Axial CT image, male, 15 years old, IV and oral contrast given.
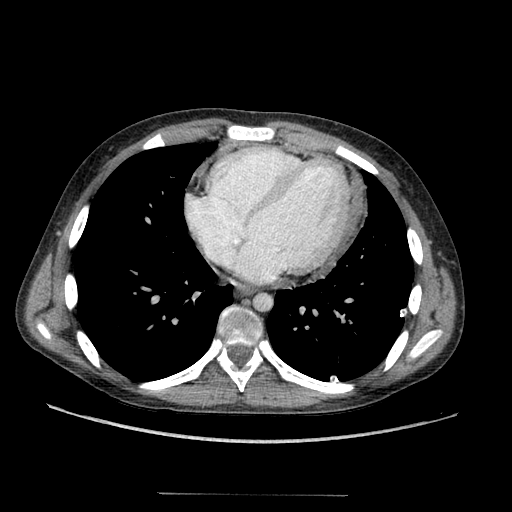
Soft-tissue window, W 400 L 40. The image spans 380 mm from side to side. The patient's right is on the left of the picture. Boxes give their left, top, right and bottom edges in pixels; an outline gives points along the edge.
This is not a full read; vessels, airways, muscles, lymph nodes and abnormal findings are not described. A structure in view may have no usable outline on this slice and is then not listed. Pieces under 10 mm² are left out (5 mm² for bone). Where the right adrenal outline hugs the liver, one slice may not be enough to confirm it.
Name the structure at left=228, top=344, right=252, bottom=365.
Spinal canal.
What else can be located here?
- Right lung: outline (181, 144) (215, 145) (192, 171) (183, 189) (183, 219) (187, 228) (185, 233) (213, 273) (209, 285) (229, 285) (231, 302) (219, 312) (209, 345) (197, 360) (170, 375) (138, 381) (114, 368) (100, 354) (82, 326) (78, 315) (74, 258) (92, 202) (108, 177) (123, 162) (141, 152) with a hole (145, 215) (152, 221) (150, 226) (143, 220) with a hole (139, 285) (147, 285) (159, 293) (161, 299) (151, 306) (151, 295) (142, 291) with a hole (196, 289) (206, 290) (196, 300) (196, 305) (190, 301) (184, 303) with a hole (173, 316) (180, 321) (176, 326) (169, 321)
- Left lung: outline (366, 173) (377, 179) (399, 209) (413, 278) (407, 302) (399, 309) (403, 323) (385, 356) (356, 377) (342, 380) (331, 373) (323, 381) (299, 371) (274, 350) (268, 334) (268, 317) (278, 292) (324, 280) (353, 244) (368, 217) with a hole (346, 297) (353, 297) (355, 301) (345, 304) (343, 300) with a hole (302, 304) (307, 309) (301, 316) (297, 309) with a hole (313, 307) (320, 313) (316, 318) (311, 314) with a hole (333, 308) (341, 313) (345, 311) (353, 323) (341, 324) (331, 311)
- Heart: outline (249, 145) (311, 152) (342, 166) (350, 189) (350, 215) (341, 246) (330, 261) (308, 273) (253, 284) (220, 269) (198, 248) (186, 221) (185, 191) (194, 178) (216, 160)
- Esophagus: left=234, top=285, right=254, bottom=298
- Bones: left=38, top=324, right=49, bottom=338; left=64, top=275, right=77, bottom=308; outline (84, 207) (87, 208) (85, 224) (77, 241) (72, 246) (70, 246) (69, 236) (71, 230) (78, 214); outline (78, 332) (84, 334) (94, 347) (98, 357) (98, 366) (90, 361) (81, 348) (77, 338); outline (215, 340) (219, 340) (222, 346) (217, 353) (204, 365) (198, 375) (193, 379) (183, 381) (181, 383) (160, 390) (151, 390) (141, 387) (143, 384) (167, 378) (190, 367) (210, 349); left=144, top=134, right=163, bottom=148; outline (224, 348) (226, 350) (227, 357) (232, 363) (230, 368) (233, 371) (247, 371) (251, 367) (246, 364) (252, 357) (255, 349) (257, 349) (262, 359) (245, 383) (243, 391) (240, 391) (237, 384) (218, 360) (218, 357); left=229, top=126, right=273, bottom=140; outline (262, 341) (266, 341) (275, 355) (294, 370) (321, 382) (332, 382) (335, 377) (338, 380) (336, 382) (337, 383) (348, 384) (352, 388) (348, 391) (341, 393) (326, 393) (302, 386) (298, 383) (285, 379) (278, 369) (263, 353) (259, 346); outline (339, 146) (353, 152) (369, 162) (376, 169) (377, 172) (373, 173) (368, 171) (339, 153) (337, 153) (336, 150); outline (404, 332) (407, 333) (407, 340) (401, 353) (393, 364) (387, 369) (385, 369) (386, 359) (390, 350) (397, 339); left=408, top=230, right=422, bottom=263; left=408, top=286, right=421, bottom=313; outline (438, 330) (440, 331) (439, 335) (423, 351) (414, 357) (410, 354) (418, 342) (426, 334)
- Skin surface: outline (197, 108) (291, 112) (325, 118) (370, 134) (406, 161) (429, 193) (447, 228) (463, 284) (461, 335) (452, 354) (437, 371) (378, 403) (351, 411) (322, 415) (207, 415) (141, 409) (116, 401) (67, 373) (25, 341) (16, 322) (18, 293) (56, 205) (78, 167) (105, 140) (132, 124) (168, 112)